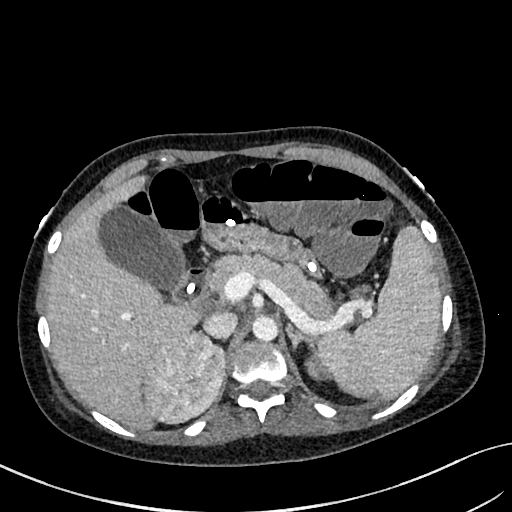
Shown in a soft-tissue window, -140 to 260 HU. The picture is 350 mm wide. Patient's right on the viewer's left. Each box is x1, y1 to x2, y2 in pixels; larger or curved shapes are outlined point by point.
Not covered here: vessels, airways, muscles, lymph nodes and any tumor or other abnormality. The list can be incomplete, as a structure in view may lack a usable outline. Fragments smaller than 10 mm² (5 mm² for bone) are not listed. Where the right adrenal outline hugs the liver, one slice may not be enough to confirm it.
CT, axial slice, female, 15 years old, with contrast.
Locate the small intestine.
Outline [218, 194, 230, 197, 269, 229, 284, 236, 293, 236, 307, 246, 319, 262, 323, 279, 313, 277, 292, 261, 281, 263, 260, 252, 228, 252, 208, 245, 202, 238, 201, 202, 207, 196]; 20.9 cm².
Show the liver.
Outline [141, 175, 146, 180, 137, 190, 98, 216, 95, 223, 97, 246, 111, 264, 144, 282, 164, 304, 196, 301, 201, 312, 192, 329, 173, 335, 151, 353, 143, 374, 142, 392, 155, 424, 145, 429, 134, 429, 89, 406, 62, 376, 51, 348, 47, 294, 50, 268, 68, 228, 106, 192]; 85.5 cm².
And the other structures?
- Gallbladder: outline [115, 206, 128, 208, 151, 220, 181, 251, 185, 268, 171, 303, 166, 303, 144, 280, 112, 262, 100, 249, 97, 238, 98, 220, 102, 213]; 23.3 cm²
- Large intestine: outline [166, 167, 174, 167, 189, 176, 199, 199, 200, 230, 191, 241, 181, 247, 177, 247, 152, 219, 126, 204, 132, 194, 141, 189, 160, 169]; outline [289, 158, 302, 158, 353, 172, 379, 184, 388, 193, 392, 208, 379, 245, 360, 274, 348, 278, 334, 275, 291, 229, 287, 233, 275, 230, 254, 215, 231, 190, 230, 178, 241, 166, 259, 161, 276, 164]; 73.2 cm²
- Right kidney: outline [189, 332, 206, 336, 222, 349, 225, 369, 221, 387, 214, 401, 200, 414, 184, 421, 166, 423, 157, 419, 146, 403, 146, 370, 158, 348, 175, 336]; 26.9 cm²
- Duodenum: outline [210, 262, 212, 262, 212, 269, 208, 274, 208, 291, 206, 294, 199, 300, 195, 299, 185, 302, 174, 303, 174, 295, 183, 282, 187, 271, 193, 267, 203, 267]; 4.6 cm²
- Pancreas: outline [256, 253, 281, 265, 288, 262, 298, 266, 307, 280, 316, 282, 323, 289, 334, 306, 334, 313, 326, 319, 315, 318, 304, 311, 271, 279, 257, 277, 248, 271, 234, 273, 226, 280, 220, 292, 216, 292, 209, 286, 209, 276, 217, 258, 227, 254]; 15.9 cm²
- Spinal canal: x1=246 y1=379 x2=274 y2=398
- Left adrenal gland: outline [287, 322, 300, 332, 309, 336, 314, 341, 315, 353, 313, 353, 309, 349, 304, 341, 300, 342, 296, 350, 293, 352, 290, 339, 285, 328, 285, 324]; 2.1 cm²
- Left kidney: outline [312, 355, 317, 359, 319, 364, 327, 373, 327, 379, 320, 380, 309, 375, 306, 369, 305, 362]; 1.7 cm²
- Spleen: outline [409, 225, 416, 226, 423, 234, 437, 271, 441, 325, 435, 351, 421, 375, 397, 396, 375, 400, 352, 395, 336, 386, 320, 362, 318, 342, 322, 336, 337, 330, 351, 334, 377, 313, 378, 296, 390, 273, 394, 240, 398, 232]; 56.4 cm²
- Bones: x1=38 y1=317 x2=49 y2=346; x1=48 y1=231 x2=61 y2=252; outline [93, 412, 97, 412, 112, 420, 133, 435, 124, 435, 102, 425, 94, 417, 92, 413]; x1=185 y1=421 x2=205 y2=435; outline [275, 350, 282, 356, 286, 367, 285, 375, 280, 379, 276, 380, 275, 382, 271, 382, 269, 380, 262, 378, 256, 378, 248, 383, 245, 383, 237, 379, 233, 375, 233, 373, 236, 370, 236, 367, 236, 371, 238, 374, 245, 374, 250, 367, 256, 368, 262, 362, 267, 362, 272, 365, 276, 364, 277, 357, 273, 353]; outline [242, 394, 259, 402, 268, 399, 274, 395, 282, 394, 284, 397, 284, 401, 281, 404, 270, 406, 265, 413, 263, 421, 260, 421, 258, 413, 253, 407, 244, 407, 238, 403, 238, 398]; x1=315 y1=403 x2=335 y2=417; outline [414, 385, 417, 386, 417, 390, 414, 396, 406, 404, 384, 416, 378, 418, 374, 417, 376, 414, 390, 407, 400, 396]; x1=421 y1=220 x2=436 y2=242; x1=442 y1=296 x2=452 y2=330
- Skin surface: outline [292, 126, 325, 126, 366, 138, 414, 175, 432, 197, 463, 248, 481, 305, 485, 352, 481, 370, 472, 387, 443, 411, 404, 429, 335, 455, 291, 463, 252, 467, 149, 463, 106, 453, 61, 431, 38, 406, 24, 375, 18, 345, 18, 298, 36, 231, 66, 187, 102, 154, 140, 138, 188, 132, 249, 132]